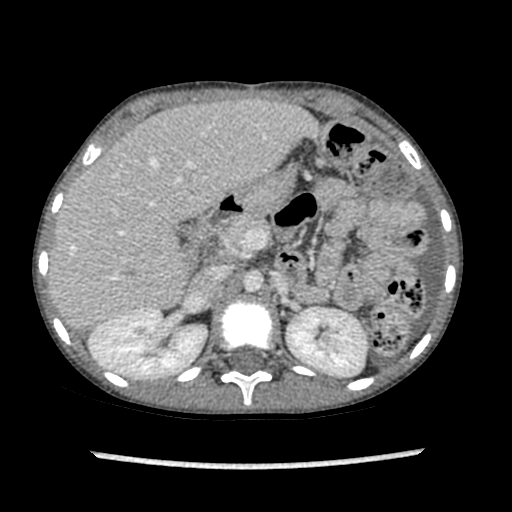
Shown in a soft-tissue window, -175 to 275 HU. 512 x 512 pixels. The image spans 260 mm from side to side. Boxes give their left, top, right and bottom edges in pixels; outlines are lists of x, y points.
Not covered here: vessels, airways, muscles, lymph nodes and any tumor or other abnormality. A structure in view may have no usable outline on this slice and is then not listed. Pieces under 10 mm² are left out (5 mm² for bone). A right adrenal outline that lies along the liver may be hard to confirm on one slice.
Pediatric CT, axial slice, female, 9 years old, IV and oral contrast given.
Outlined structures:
[{"structure": "spinal canal", "location": ["outline (244, 345) (254, 346) (261, 353) (262, 363) (256, 371) (250, 373) (243, 373) (234, 369) (230, 363) (230, 353) (234, 349)"]},
{"structure": "liver", "location": ["outline (236, 99) (298, 105) (312, 115) (320, 130) (298, 140) (270, 170) (228, 189) (201, 213) (180, 223) (177, 242) (189, 266) (183, 297) (178, 305) (138, 305) (82, 331) (70, 328) (50, 299) (48, 276) (56, 220) (71, 186) (116, 141) (146, 119) (173, 108)"], "area": "about 83.4 cm² on this slice"},
{"structure": "stomach", "location": ["outline (292, 164) (294, 166) (292, 184) (289, 190) (282, 197) (272, 204) (259, 210) (253, 209) (245, 203) (240, 194) (240, 190) (242, 188) (260, 179) (286, 169)"], "area": "about 3.6 cm² on this slice"},
{"structure": "pancreas", "location": ["outline (251, 215) (257, 215) (263, 218) (266, 221) (269, 230) (259, 226) (249, 227) (244, 233) (244, 238) (247, 244) (255, 253) (254, 255) (247, 259) (233, 257) (228, 253) (223, 246) (222, 238) (230, 226) (243, 218)"], "area": "about 2.8 cm² on this slice"},
{"structure": "duodenum", "location": ["outline (233, 190) (237, 192) (247, 211) (243, 216) (228, 225) (220, 238) (221, 248) (231, 261) (198, 265) (190, 259) (184, 248) (184, 230) (187, 225) (204, 214)"], "area": "about 6.7 cm² on this slice"},
{"structure": "small intestine", "location": ["outline (325, 175) (341, 178) (372, 198) (421, 202) (427, 215) (423, 226) (429, 243) (417, 263) (418, 273) (391, 274) (385, 281) (385, 292) (379, 301) (364, 303) (353, 310) (328, 302) (299, 301) (291, 290) (291, 273) (281, 272) (274, 265) (280, 242) (272, 229) (271, 213) (292, 195) (311, 189)"], "area": "about 38.9 cm² on this slice"},
{"structure": "large intestine", "location": ["outline (333, 118) (349, 122) (370, 133) (415, 176) (415, 193) (403, 198) (376, 197) (330, 164) (319, 151) (319, 141) (325, 125)", "outline (397, 274) (420, 277) (423, 280) (425, 301) (420, 316) (412, 323) (403, 350) (395, 356) (386, 357) (375, 353) (370, 346) (371, 316) (373, 307) (386, 296) (387, 281)"], "area": "about 20.3 cm² on this slice"},
{"structure": "right kidney", "location": ["outline (139, 307) (158, 310) (169, 328) (191, 324) (203, 324) (206, 327) (205, 341) (191, 363) (166, 377) (131, 379) (95, 361) (88, 348) (90, 332) (120, 314)"], "area": "about 15.8 cm² on this slice"},
{"structure": "left kidney", "location": ["outline (313, 305) (344, 310) (361, 324) (366, 338) (366, 355) (362, 369) (358, 373) (346, 378) (327, 375) (299, 360) (288, 349) (286, 326) (299, 312)"], "area": "about 11.8 cm² on this slice"},
{"structure": "skeleton", "location": ["left=38, top=251, right=48, bottom=275", "left=51, top=193, right=62, bottom=212", "left=53, top=318, right=70, bottom=343", "left=83, top=144, right=100, bottom=164", "left=105, top=372, right=127, bottom=386", "left=178, top=367, right=200, bottom=381", "outline (238, 301) (247, 304) (259, 304) (267, 310) (271, 320) (271, 329) (267, 340) (268, 346) (266, 348) (248, 343) (235, 347) (228, 347) (228, 342) (222, 334) (223, 328) (221, 319) (228, 306)", "outline (232, 371) (236, 371) (245, 376) (250, 376) (257, 371) (264, 371) (268, 373) (271, 376) (271, 378) (267, 381) (259, 381) (253, 386) (250, 397) (250, 403) (246, 404) (244, 402) (244, 396) (239, 385) (233, 381) (224, 382) (221, 379) (221, 377) (224, 374)", "left=293, top=366, right=314, bottom=375", "left=348, top=378, right=373, bottom=390", "left=399, top=141, right=421, bottom=168", "left=410, top=334, right=430, bottom=358", "left=440, top=210, right=451, bottom=231", "left=445, top=265, right=455, bottom=292"]},
{"structure": "outer skin contour", "location": ["outline (203, 80) (245, 83) (300, 80) (326, 82) (351, 89) (380, 106) (410, 134) (443, 182) (461, 231) (463, 266) (458, 297) (449, 323) (433, 351) (410, 375) (383, 393) (346, 407) (301, 414) (166, 411) (123, 401) (104, 392) (69, 363) (52, 339) (40, 313) (32, 280) (36, 231) (51, 188) (94, 127) (123, 100) (149, 88)"]}]